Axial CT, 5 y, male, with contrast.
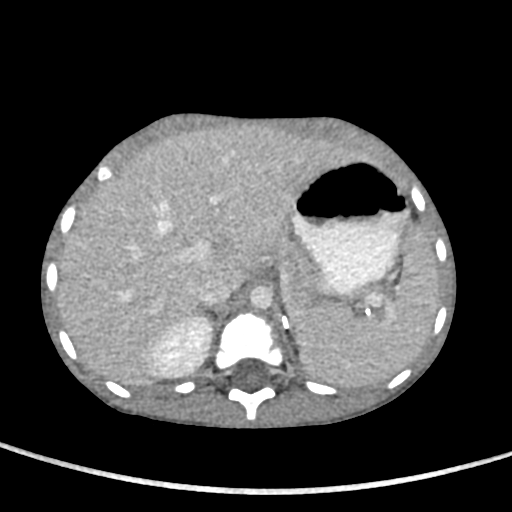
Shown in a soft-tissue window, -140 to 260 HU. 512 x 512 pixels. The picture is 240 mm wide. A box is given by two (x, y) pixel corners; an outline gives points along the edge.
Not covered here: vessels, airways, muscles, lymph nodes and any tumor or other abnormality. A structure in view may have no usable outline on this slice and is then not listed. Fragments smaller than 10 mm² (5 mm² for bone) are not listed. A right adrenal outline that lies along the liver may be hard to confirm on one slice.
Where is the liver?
Outline (220, 123) (303, 132) (347, 144) (363, 153) (330, 165) (297, 192) (254, 274) (230, 300) (210, 311) (178, 317) (145, 339) (137, 351) (136, 362) (138, 370) (152, 379) (152, 383) (131, 386) (102, 377) (75, 351) (58, 309) (59, 259) (72, 223) (84, 203) (146, 143) (176, 130).
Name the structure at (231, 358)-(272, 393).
Vertebral canal.
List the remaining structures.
Spleen: outline (413, 223) (418, 224) (430, 238) (440, 269) (437, 312) (420, 354) (397, 374) (368, 388) (346, 389) (315, 378) (298, 356) (292, 331) (303, 326) (313, 310) (322, 304) (336, 304) (360, 313) (385, 309) (400, 285) (403, 239) (408, 226)
Stomach: outline (362, 157) (374, 158) (394, 173) (408, 197) (411, 221) (403, 233) (399, 263) (391, 274) (369, 291) (345, 299) (320, 289) (309, 259) (288, 228) (286, 214) (299, 192) (317, 175) (334, 165)
Pancreas: outline (284, 222) (291, 237) (308, 261) (317, 286) (322, 294) (321, 301) (307, 309) (300, 310) (293, 305) (290, 299) (290, 287) (286, 268) (268, 252)
Right kidney: outline (189, 316) (203, 316) (213, 323) (211, 346) (203, 362) (195, 371) (184, 377) (157, 379) (145, 375) (138, 366) (138, 353) (143, 344) (165, 325)
Bone: (46, 263)-(57, 290); (59, 331)-(76, 358); (61, 207)-(75, 232); (98, 167)-(111, 180); (106, 381)-(129, 397); (175, 382)-(194, 393); (216, 314)-(281, 368); outline (265, 387) (271, 388) (274, 392) (274, 395) (270, 398) (264, 399) (258, 404) (253, 419) (249, 419) (247, 417) (246, 408) (239, 401) (231, 400) (228, 397) (230, 391) (234, 388) (248, 394) (252, 394); (307, 382)-(335, 394); (388, 370)-(410, 388); (411, 187)-(424, 210); (434, 307)-(446, 333); (436, 239)-(446, 260)
Body surface (skin): outline (185, 112) (339, 118) (380, 138) (413, 171) (435, 204) (447, 231) (455, 263) (456, 291) (451, 324) (441, 349) (424, 373) (400, 395) (363, 415) (328, 425) (215, 431) (167, 425) (118, 411) (96, 397) (68, 369) (50, 338) (41, 306) (41, 266) (52, 226) (75, 188) (115, 144) (158, 118)